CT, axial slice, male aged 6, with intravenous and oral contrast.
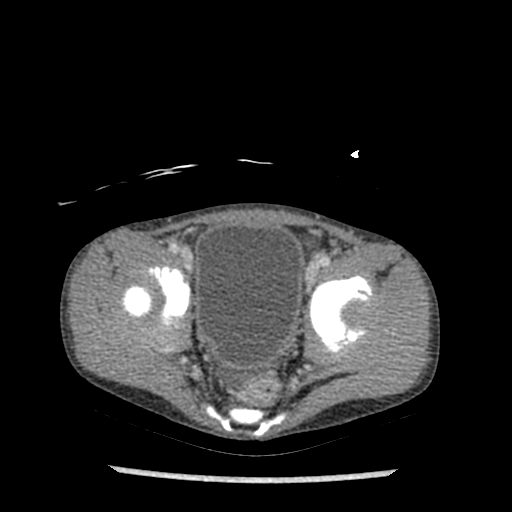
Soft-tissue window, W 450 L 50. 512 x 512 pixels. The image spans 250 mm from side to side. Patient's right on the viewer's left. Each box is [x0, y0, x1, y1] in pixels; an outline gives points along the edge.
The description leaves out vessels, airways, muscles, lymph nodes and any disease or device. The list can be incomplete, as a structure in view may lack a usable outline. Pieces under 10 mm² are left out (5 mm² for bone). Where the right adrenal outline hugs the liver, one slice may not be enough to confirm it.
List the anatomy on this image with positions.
Urinary bladder: outline 236,222 265,222 282,226 296,236 303,251 301,297 294,331 277,359 259,369 237,369 220,361 203,342 195,313 196,249 200,236 214,226
Rectum: outline 258,374 277,375 280,377 283,388 279,398 276,401 270,405 241,407 234,405 226,398 224,394 228,390 249,376
Right proximal femur: outline 132,287 137,287 141,289 148,297 148,306 142,312 132,312 127,309 124,303 126,293
Other bones: outline 156,267 160,269 167,267 170,272 175,268 177,269 182,275 182,280 187,284 189,288 189,302 185,312 182,315 170,315 170,318 164,316 163,312 166,304 166,296 162,290 162,286 158,278 156,277 153,271; outline 209,406 223,420 228,421 230,428 229,430 224,428 219,419 211,416 208,413 207,408; [230, 409, 262, 423]; outline 279,416 283,416 279,423 272,424 260,435 256,435 254,433 263,422 268,422; outline 355,276 365,280 370,293 365,299 352,297 340,308 339,317 345,328 344,335 350,330 355,332 357,337 351,342 346,337 341,339 336,343 339,348 337,351 333,351 322,341 312,325 310,317 312,295 321,284 333,280 349,279
Skin surface: outline 236,202 269,202 302,208 374,232 402,246 425,271 439,311 439,355 427,386 408,401 374,415 319,431 248,443 183,427 87,381 72,366 60,334 60,294 74,257 91,240 113,228